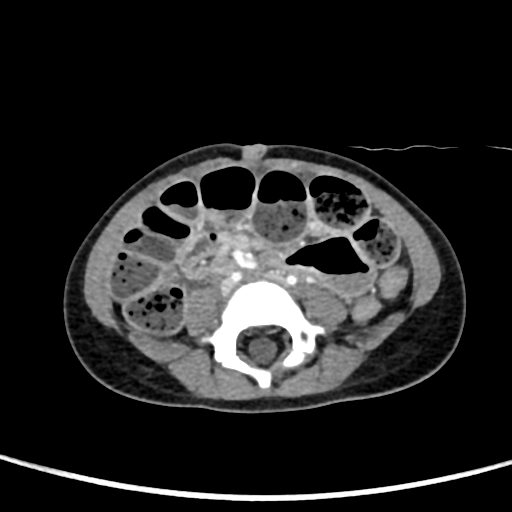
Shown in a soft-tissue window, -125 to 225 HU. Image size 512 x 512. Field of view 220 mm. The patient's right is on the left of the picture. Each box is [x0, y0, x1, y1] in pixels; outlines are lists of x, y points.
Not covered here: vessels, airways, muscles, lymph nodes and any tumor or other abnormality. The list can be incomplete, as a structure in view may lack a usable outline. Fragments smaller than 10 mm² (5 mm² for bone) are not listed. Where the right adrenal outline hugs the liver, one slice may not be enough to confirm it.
Pediatric CT, axial slice, girl aged 2, contrast given.
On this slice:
[{"structure": "large intestine", "location": ["outline 225,164 309,171 355,183 372,201 369,213 386,218 399,233 399,256 392,265 400,264 407,271 405,287 395,297 384,298 380,293 379,280 389,268 374,267 350,237 323,227 315,219 309,222 301,239 280,246 257,237 246,217 239,218 232,227 204,219 194,225 177,258 186,298 185,321 181,329 166,337 131,327 124,317 122,304 113,298 108,288 112,261 122,234 170,183", "[195, 266, 209, 280]", "[352, 296, 380, 323]"]},
{"structure": "small intestine", "location": ["outline 203,221 247,232 272,247 308,245 328,236 343,236 376,272 375,280 364,292 342,297 313,276 297,275 284,269 261,269 255,255 244,249 231,251 239,266 235,272 214,274 210,266 215,258 208,255 197,263 189,279 178,262 195,227"]},
{"structure": "skeleton", "location": ["outline 260,281 282,288 304,319 323,330 314,335 313,349 304,352 302,360 291,366 283,363 293,350 292,337 283,326 274,323 249,325 238,333 235,354 249,367 269,373 267,387 262,387 249,373 224,366 215,358 215,347 209,340 222,325 222,315 236,291 242,286"]},
{"structure": "outer skin contour", "location": ["outline 215,144 295,145 340,154 369,167 420,207 453,248 465,288 463,328 457,345 444,364 424,380 386,395 269,413 236,413 147,403 121,395 96,380 76,356 64,322 64,287 79,246 111,204 140,178 180,154"]}]